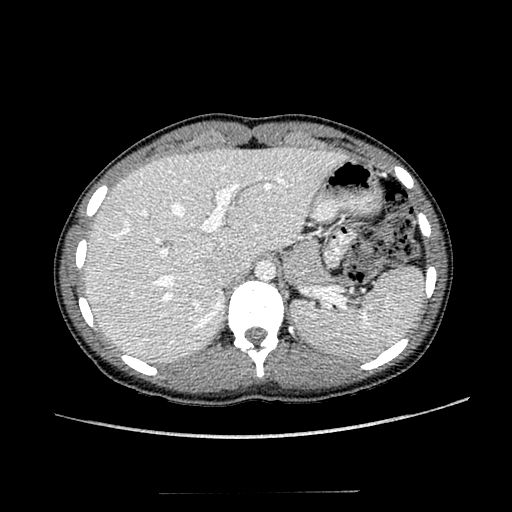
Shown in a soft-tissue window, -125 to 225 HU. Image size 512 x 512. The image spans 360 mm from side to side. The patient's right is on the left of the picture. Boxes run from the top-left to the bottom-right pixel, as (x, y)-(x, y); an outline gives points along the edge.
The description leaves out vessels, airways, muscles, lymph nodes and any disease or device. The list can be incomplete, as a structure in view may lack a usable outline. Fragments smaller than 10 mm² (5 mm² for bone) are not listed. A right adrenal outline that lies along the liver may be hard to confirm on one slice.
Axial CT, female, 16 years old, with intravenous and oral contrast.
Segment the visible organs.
- Spinal canal: (246, 327)-(265, 344)
- Liver: outline (273, 147) (317, 149) (346, 155) (319, 181) (296, 238) (265, 249) (244, 273) (227, 279) (223, 320) (210, 343) (202, 350) (172, 361) (151, 362) (114, 345) (99, 326) (85, 287) (85, 258) (90, 236) (112, 190) (133, 171) (165, 158) (212, 150)
- Spleen: outline (403, 266) (413, 266) (421, 272) (421, 314) (403, 337) (378, 355) (367, 360) (344, 359) (312, 347) (297, 333) (289, 313) (293, 300) (311, 301) (335, 311) (351, 310) (373, 290) (384, 274)
- Stomach: outline (347, 159) (361, 161) (373, 171) (381, 189) (381, 207) (374, 215) (361, 216) (344, 211) (330, 221) (320, 223) (309, 214) (314, 194) (328, 172) (335, 165)
- Pancreas: (284, 239)-(334, 284)
- Small intestine: outline (344, 223) (356, 223) (357, 228) (345, 252) (341, 257) (339, 264) (335, 268) (331, 268) (327, 266) (323, 258) (324, 246) (332, 231) (337, 226)
- Large intestine: outline (391, 178) (396, 179) (405, 188) (413, 204) (416, 214) (414, 239) (419, 246) (420, 255) (405, 263) (383, 268) (364, 286) (351, 285) (342, 278) (342, 262) (359, 232) (383, 212) (384, 186)
- Bones: (75, 240)-(86, 268); (79, 298)-(93, 325); outline (102, 186) (105, 186) (107, 189) (105, 197) (96, 211) (93, 214) (89, 215) (86, 211) (88, 202) (94, 192); outline (124, 355) (140, 359) (149, 366) (155, 368) (156, 372) (152, 375) (147, 375) (135, 370) (122, 359) (122, 356); outline (247, 281) (265, 281) (273, 286) (280, 295) (283, 305) (283, 315) (276, 333) (278, 341) (263, 361) (263, 375) (261, 376) (256, 374) (255, 362) (248, 353) (251, 349) (242, 350) (234, 344) (236, 338) (228, 323) (231, 296) (236, 288) with a hole (252, 326) (259, 326) (267, 331) (265, 339) (260, 344) (264, 348) (258, 352) (251, 348) (252, 344) (244, 337) (244, 332); outline (402, 339) (405, 339) (407, 343) (405, 347) (395, 357) (371, 369) (365, 369) (362, 367) (365, 363) (374, 360) (384, 351); outline (397, 166) (404, 169) (411, 177) (413, 184) (410, 188) (404, 185) (395, 174) (394, 169); (418, 213)-(430, 236); (425, 267)-(436, 296)
- Skin surface: outline (214, 113) (250, 117) (306, 114) (339, 122) (389, 147) (422, 180) (447, 226) (453, 275) (439, 327) (427, 349) (405, 373) (359, 393) (314, 403) (246, 401) (206, 407) (175, 403) (129, 389) (106, 376) (79, 346) (62, 316) (54, 287) (56, 247) (74, 204) (106, 165) (142, 138) (181, 120)